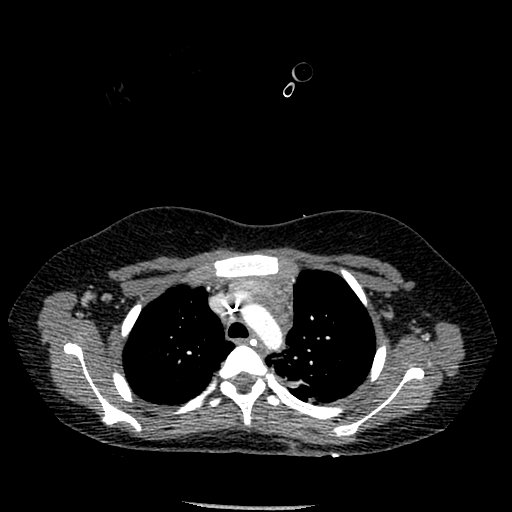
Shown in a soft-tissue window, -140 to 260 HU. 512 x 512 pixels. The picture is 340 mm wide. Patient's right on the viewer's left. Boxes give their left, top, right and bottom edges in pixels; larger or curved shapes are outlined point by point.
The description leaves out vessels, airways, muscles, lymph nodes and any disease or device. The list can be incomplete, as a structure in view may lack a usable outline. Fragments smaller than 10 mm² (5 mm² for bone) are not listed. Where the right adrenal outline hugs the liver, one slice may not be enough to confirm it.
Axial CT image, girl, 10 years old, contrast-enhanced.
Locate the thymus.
Outline (238, 279) (253, 279) (268, 283) (275, 289) (275, 292) (268, 293) (250, 287) (230, 290) (230, 283).
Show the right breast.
Outline (166, 206) (191, 208) (226, 218) (237, 225) (236, 234) (223, 243) (196, 248) (125, 255) (108, 255) (99, 248) (98, 237) (108, 226) (140, 210).
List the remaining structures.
Right lung: outline (178, 287) (204, 289) (207, 305) (219, 319) (223, 337) (229, 343) (229, 352) (198, 394) (181, 403) (154, 403) (142, 398) (131, 387) (123, 364) (124, 348) (143, 309) (169, 289)
Spinal canal: outline (242, 372) (249, 374) (254, 379) (252, 386) (246, 390) (239, 389) (235, 386) (233, 382) (235, 376)
Esophagus: left=245, top=335, right=261, bottom=348
Left lung: outline (316, 270) (335, 274) (350, 288) (369, 317) (375, 343) (371, 365) (364, 379) (346, 395) (329, 401) (318, 395) (308, 395) (305, 399) (297, 397) (293, 391) (309, 384) (300, 377) (290, 379) (276, 370) (276, 365) (284, 360) (290, 348) (286, 338) (294, 325) (294, 286) (302, 272)
Left breast: outline (337, 210) (365, 210) (389, 216) (421, 236) (426, 242) (427, 250) (420, 253) (398, 252) (339, 237) (305, 232) (298, 227) (298, 223) (303, 218)
Bones: outline (67, 343) (73, 343) (81, 348) (83, 355) (83, 364) (91, 379) (91, 382) (97, 389) (99, 394) (110, 405) (131, 416) (140, 427) (138, 431) (129, 422) (123, 420) (118, 420) (110, 424) (106, 423) (103, 420) (103, 407) (86, 378) (81, 362) (74, 354) (69, 354) (64, 351) (64, 346); outline (114, 374) (119, 374) (127, 384) (131, 398) (129, 401) (125, 400) (116, 389) (113, 380); outline (138, 305) (140, 307) (139, 313) (128, 332) (125, 335) (123, 335) (122, 324) (129, 312) (135, 306); outline (212, 384) (214, 384) (213, 389) (203, 396) (201, 403) (198, 407) (183, 412) (181, 410) (190, 401) (205, 393); outline (248, 255) (262, 255) (276, 258) (278, 268) (277, 271) (275, 273) (265, 275) (244, 275) (234, 277) (225, 277) (216, 274) (216, 269) (214, 266) (215, 262) (232, 257); outline (241, 345) (252, 349) (259, 356) (266, 369) (265, 372) (271, 374) (294, 397) (313, 406) (338, 408) (337, 414) (328, 418) (317, 418) (303, 413) (281, 400) (276, 405) (269, 403) (268, 398) (270, 396) (276, 398) (278, 396) (269, 386) (266, 375) (241, 371) (225, 380) (235, 387) (238, 394) (248, 394) (259, 378) (265, 384) (262, 392) (252, 404) (249, 414) (250, 421) (246, 424) (241, 408) (222, 392) (220, 385) (225, 379) (219, 374) (228, 356); outline (413, 367) (420, 368) (424, 373) (423, 377) (420, 379) (412, 378) (406, 381) (388, 403) (364, 420) (353, 433) (347, 435) (338, 435) (334, 431) (334, 429) (338, 426) (349, 425) (364, 418) (380, 406) (397, 388) (406, 372); outline (342, 271) (345, 271) (351, 275) (359, 284) (366, 299) (365, 303) (360, 299) (344, 278); outline (382, 347) (385, 348) (384, 363) (379, 375) (375, 379) (372, 379) (371, 372) (374, 357) (376, 352)
Skin surface: outline (158, 206) (203, 210) (247, 224) (273, 224) (331, 210) (367, 210) (395, 218) (418, 233) (477, 292) (494, 333) (489, 359) (467, 399) (441, 430) (419, 441) (378, 453) (299, 457) (136, 451) (96, 441) (66, 425) (44, 399) (16, 344) (10, 313) (28, 282) (56, 253) (129, 214)